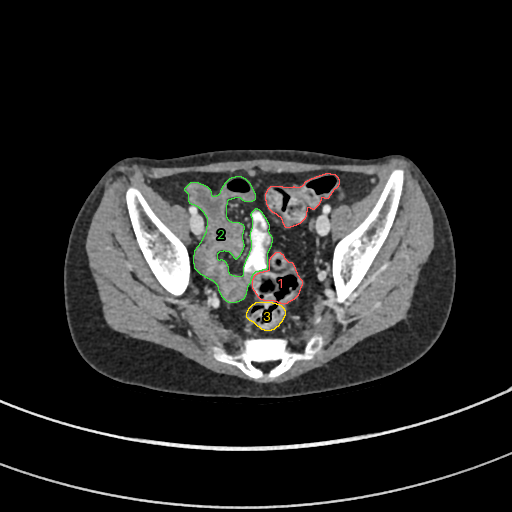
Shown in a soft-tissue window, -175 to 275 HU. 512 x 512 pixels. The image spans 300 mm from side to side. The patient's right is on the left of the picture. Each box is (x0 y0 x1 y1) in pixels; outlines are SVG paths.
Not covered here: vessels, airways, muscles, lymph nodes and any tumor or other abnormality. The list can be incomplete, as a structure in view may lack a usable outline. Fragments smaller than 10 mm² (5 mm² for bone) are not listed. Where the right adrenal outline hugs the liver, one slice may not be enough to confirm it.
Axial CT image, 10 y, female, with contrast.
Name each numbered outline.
1: large intestine
2: small intestine
3: rectum
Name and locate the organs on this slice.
Small intestine at outline M235 176H241L250 183L255 199L244 201L235 197L227 201V218L244 226V246L236 259L224 250L217 254V258L226 262L230 274H243L251 247L250 214L255 208L266 218L272 242L267 253V268L252 275L243 299L228 302L221 296L217 285L194 268V250L206 231L207 218L197 206L189 203L184 188L190 182H198L207 186L215 196L224 183Z. Large intestine at (252 252 302 304); outline M325 173L335 174L339 179L338 186L328 198L322 197L314 209L308 207L306 216L300 223L285 227L281 218L272 212L266 204L265 193L267 189L270 186L299 187L305 181Z. Rectum at (246 302 285 330). The skeleton is at outline M132 188L141 194L157 218L183 244L187 251L189 278L185 289L178 295L168 291L159 282L140 248L126 201V194Z; outline M313 339L314 341L311 345L313 353L309 358L297 359L288 369L274 377H272L270 373L280 364L281 361L279 359L252 361L251 364L261 373V375L259 377H251L236 365L221 361L216 357V354L218 353H223L229 356L240 355L245 351L246 344L250 340H282L285 343V350L288 353L303 355L306 352L308 344Z; outline M396 170L402 172L403 180L389 231L359 283L344 300L340 301L332 273L335 248L369 215L390 176Z. Outer skin contour: outline M218 150H306L350 159L401 156L412 162L443 207L455 250L453 300L443 330L435 342L414 363L382 379L324 393L277 399L255 396L228 399L165 393L115 381L91 366L74 344L64 304L66 248L82 205L100 179L123 160L173 159Z.